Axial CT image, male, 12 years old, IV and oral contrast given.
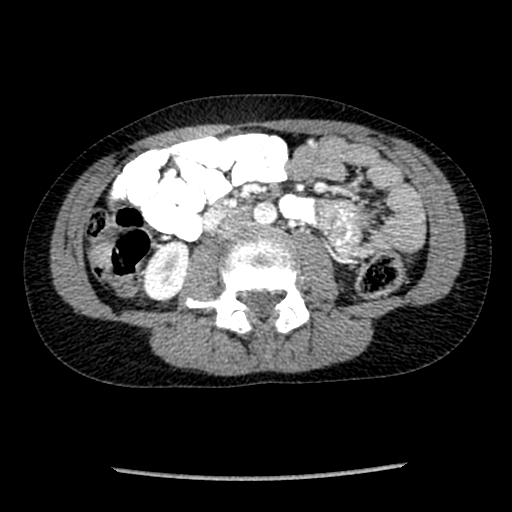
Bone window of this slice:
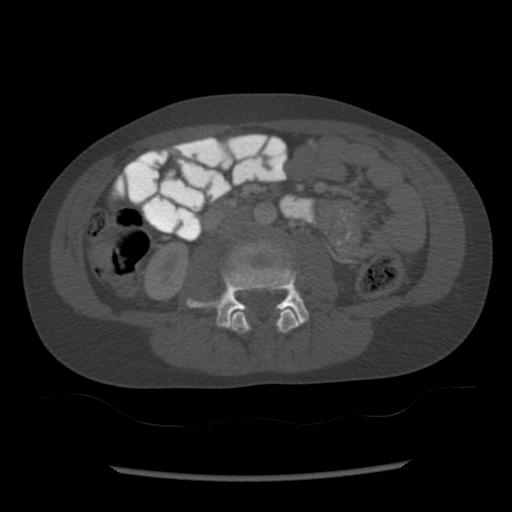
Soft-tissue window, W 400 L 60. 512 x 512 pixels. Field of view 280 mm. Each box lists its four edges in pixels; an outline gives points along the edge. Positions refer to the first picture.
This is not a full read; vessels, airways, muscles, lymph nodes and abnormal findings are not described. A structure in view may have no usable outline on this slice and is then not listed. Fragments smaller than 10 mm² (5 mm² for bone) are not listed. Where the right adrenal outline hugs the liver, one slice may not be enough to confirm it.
On this slice:
- Duodenum: outline (247, 204) (251, 206) (248, 210) (238, 213) (230, 213) (218, 223) (213, 231) (206, 232) (204, 230) (202, 218) (204, 213) (208, 209) (238, 209)
- Small intestine: outline (239, 133) (278, 136) (286, 143) (289, 159) (299, 145) (325, 135) (336, 134) (349, 144) (362, 142) (372, 146) (381, 157) (401, 170) (402, 182) (410, 184) (421, 198) (427, 222) (423, 245) (414, 252) (388, 246) (364, 257) (347, 259) (339, 255) (315, 226) (282, 214) (278, 203) (286, 194) (344, 198) (369, 214) (370, 224) (361, 238) (365, 243) (393, 213) (387, 203) (388, 193) (369, 181) (368, 168) (348, 162) (345, 164) (347, 175) (340, 182) (315, 177) (241, 183) (201, 210) (202, 231) (191, 242) (158, 230) (135, 204) (115, 197) (113, 183) (117, 175) (140, 154) (197, 138) (221, 138)
- Large intestine: outline (109, 185) (115, 201) (130, 204) (140, 212) (151, 238) (149, 252) (141, 265) (139, 289) (130, 297) (117, 295) (105, 287) (94, 275) (88, 258) (85, 237) (88, 217); left=355, top=249, right=404, bottom=299
- Right kidney: left=144, top=242, right=188, bottom=299
- Skeleton: outline (260, 239) (282, 244) (280, 247) (289, 254) (287, 259) (293, 263) (289, 264) (290, 268) (296, 272) (294, 285) (309, 314) (303, 323) (286, 332) (278, 330) (275, 322) (279, 311) (275, 307) (287, 295) (284, 289) (269, 290) (264, 287) (238, 290) (235, 293) (235, 298) (246, 307) (243, 312) (250, 326) (250, 329) (242, 333) (218, 326) (215, 307) (189, 307) (186, 304) (188, 298) (203, 302) (217, 300) (226, 288) (222, 270) (229, 268) (227, 260) (233, 248) (238, 243) (242, 246) (245, 242) (256, 244)
- Outer skin contour: outline (223, 94) (300, 94) (343, 102) (418, 133) (457, 164) (475, 188) (487, 216) (491, 269) (480, 313) (468, 334) (452, 351) (425, 367) (398, 375) (236, 387) (113, 385) (74, 371) (50, 352) (32, 320) (23, 280) (28, 229) (50, 186) (83, 151) (115, 130) (165, 106)